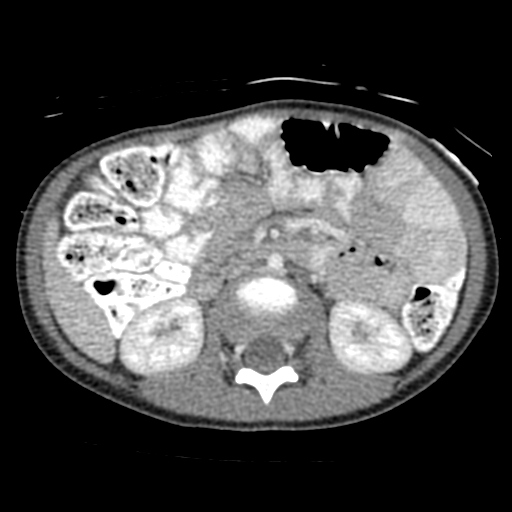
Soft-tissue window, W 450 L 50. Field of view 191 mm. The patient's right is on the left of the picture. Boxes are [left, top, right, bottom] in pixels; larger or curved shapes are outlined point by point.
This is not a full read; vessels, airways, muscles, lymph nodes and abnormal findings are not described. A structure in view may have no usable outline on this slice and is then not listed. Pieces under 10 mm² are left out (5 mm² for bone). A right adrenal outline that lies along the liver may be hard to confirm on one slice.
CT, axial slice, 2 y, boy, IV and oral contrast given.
Outlined structures:
- Liver: outline 52,216 58,221 53,257 62,271 102,312 115,349 114,357 109,363 100,363 75,346 62,331 48,303 43,283 41,244 44,229
- Duodenum: outline 291,240 304,240 315,244 323,255 320,266 315,270 307,270 299,267 282,254 274,253 231,266 226,271 220,288 212,298 200,299 193,294 192,279 198,267 229,247 240,243 263,244
- Small intestine: outline 253,115 277,116 274,126 283,161 292,172 306,177 369,176 389,158 395,138 400,140 426,165 454,201 467,239 467,261 439,281 416,280 401,301 397,315 365,297 349,295 330,299 324,294 314,277 325,261 319,237 327,234 338,242 345,232 316,217 274,213 253,227 251,241 233,241 204,261 191,263 168,258 154,239 141,233 140,210 152,208 162,199 170,170 181,156 181,142 215,132
- Large intestine: outline 163,141 178,143 179,156 167,172 159,200 139,209 137,230 156,244 167,260 191,266 191,275 184,294 158,301 139,312 116,340 101,307 56,259 56,243 67,230 62,220 63,207 67,199 82,188 80,173 88,168 96,169 101,156 125,146 155,145; outline 289,114 347,120 382,129 392,135 393,145 382,163 363,175 300,173 287,164 277,131 279,119; outline 462,266 465,267 465,278 459,290 455,311 446,331 431,351 427,353 416,351 413,340 401,319 402,307 408,294 416,283 438,284
- Right kidney: outline 186,297 195,299 202,309 204,335 198,356 186,366 163,373 140,375 129,370 119,353 120,341 128,325 138,315 158,304
- Left kidney: outline 348,298 377,304 400,324 412,344 411,356 403,366 388,372 360,373 346,369 337,361 329,341 329,315 336,302
- Bones: outline 283,366 290,366 298,377 293,382 285,381 281,383 274,390 267,403 264,402 259,391 253,385 244,382 238,383 235,380 236,375 242,368 249,368 262,375 269,375; outline 259,278 266,278 272,282 278,282 290,286 294,290 295,301 290,307 282,308 282,312 270,311 267,309 258,309 256,312 251,306 238,296 237,291 242,284
- Skin surface: outline 274,99 341,104 399,120 443,144 468,168 487,207 498,255 498,280 493,304 468,347 436,381 400,405 363,421 314,430 228,431 181,426 114,403 62,373 34,341 22,314 16,281 16,245 21,221 42,180 69,155 112,134